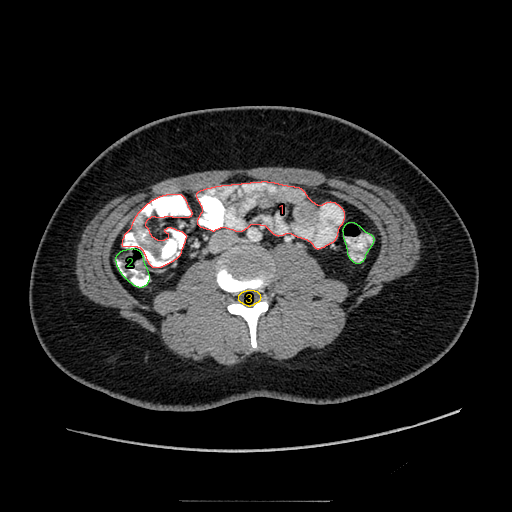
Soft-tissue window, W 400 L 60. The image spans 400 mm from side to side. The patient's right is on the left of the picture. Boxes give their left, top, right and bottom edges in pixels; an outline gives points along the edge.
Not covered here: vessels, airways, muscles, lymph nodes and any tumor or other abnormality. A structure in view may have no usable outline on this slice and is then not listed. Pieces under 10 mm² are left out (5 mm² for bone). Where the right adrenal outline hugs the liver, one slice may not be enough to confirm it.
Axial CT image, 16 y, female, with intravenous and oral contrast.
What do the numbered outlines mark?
1: small intestine
2: large intestine
3: spinal canal
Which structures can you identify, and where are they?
- Large intestine: outline (131, 248) (137, 249) (141, 252) (149, 274) (149, 280) (147, 284) (142, 287) (135, 286) (129, 282) (121, 274) (116, 265) (116, 255) (122, 250); outline (348, 222) (356, 223) (366, 232) (371, 234) (374, 238) (372, 245) (365, 255) (365, 258) (360, 263) (353, 262) (347, 254) (342, 229) (344, 225)
- Small intestine: outline (166, 194) (181, 194) (192, 214) (189, 217) (152, 216) (146, 221) (145, 225) (149, 232) (158, 240) (168, 237) (168, 234) (164, 231) (167, 227) (182, 231) (186, 235) (181, 253) (176, 259) (161, 267) (152, 267) (139, 247) (122, 246) (121, 244) (124, 234) (131, 227) (137, 213) (151, 200); outline (261, 181) (299, 187) (318, 205) (330, 201) (338, 204) (344, 211) (344, 219) (335, 240) (317, 249) (306, 239) (290, 233) (275, 235) (264, 225) (251, 224) (242, 231) (225, 227) (212, 231) (197, 224) (202, 211) (196, 197) (198, 191)
- Spinal canal: outline (246, 290) (257, 291) (261, 297) (260, 300) (250, 306) (240, 302) (238, 300) (238, 295)
- Bones: outline (222, 270) (224, 270) (234, 279) (239, 281) (246, 281) (252, 279) (259, 280) (261, 282) (260, 286) (256, 288) (246, 288) (238, 292) (226, 291) (218, 285) (217, 281) (217, 275); outline (260, 301) (265, 301) (268, 305) (268, 308) (258, 316) (256, 323) (256, 346) (254, 348) (251, 345) (250, 330) (247, 321) (241, 315) (229, 312) (227, 307) (233, 303) (239, 303) (246, 307) (253, 307)
- Skin surface: outline (234, 106) (289, 106) (351, 122) (395, 148) (446, 197) (473, 244) (478, 281) (475, 302) (465, 327) (452, 347) (434, 364) (398, 385) (342, 403) (316, 405) (273, 397) (250, 397) (200, 411) (157, 411) (121, 401) (80, 383) (47, 355) (36, 335) (30, 314) (30, 277) (44, 231) (72, 184) (98, 155) (141, 126) (184, 112)